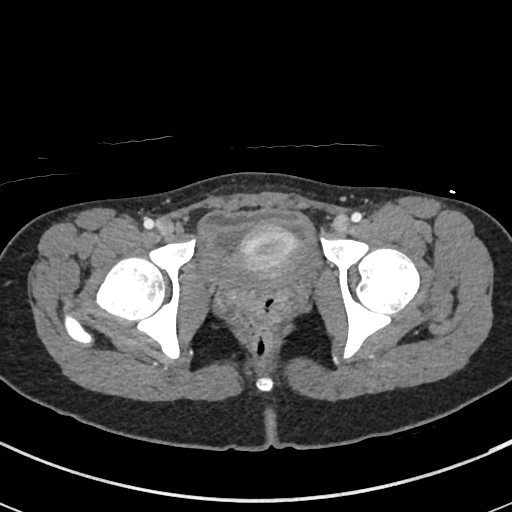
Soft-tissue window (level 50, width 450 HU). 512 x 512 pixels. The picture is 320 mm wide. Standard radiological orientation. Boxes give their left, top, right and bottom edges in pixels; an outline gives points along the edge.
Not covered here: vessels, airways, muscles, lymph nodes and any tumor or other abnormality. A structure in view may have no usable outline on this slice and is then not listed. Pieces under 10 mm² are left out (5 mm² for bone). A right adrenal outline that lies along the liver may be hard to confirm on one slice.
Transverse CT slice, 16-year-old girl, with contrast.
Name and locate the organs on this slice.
[{"structure": "right femoral head", "location": ["outline (66, 310) (71, 312) (82, 328) (92, 335) (93, 341) (91, 344) (86, 345) (79, 343) (72, 339) (66, 333) (64, 327) (64, 312)", "outline (130, 257) (142, 258) (156, 267) (165, 284) (165, 295) (160, 306) (153, 314) (140, 320) (128, 320) (116, 316) (104, 310) (95, 300) (96, 292) (111, 267)"]},
{"structure": "urinary bladder", "location": ["outline (254, 209) (284, 209) (303, 213) (310, 219) (313, 225) (315, 240) (303, 241) (299, 233) (290, 227) (281, 223) (265, 222) (242, 230) (222, 231) (217, 235) (215, 249) (204, 253) (198, 251) (197, 225) (205, 215) (212, 211) (235, 212)"]},
{"structure": "uterus and cervix", "location": ["outline (263, 224) (284, 226) (297, 238) (293, 260) (293, 310) (281, 323) (272, 323) (258, 316) (241, 317) (222, 301) (227, 266) (232, 255) (245, 235)"]},
{"structure": "rectum", "location": ["left=246, top=318, right=275, bottom=370"]},
{"structure": "left femoral head", "location": ["outline (381, 248) (394, 249) (406, 255) (419, 275) (419, 287) (416, 293) (408, 303) (394, 313) (372, 311) (364, 306) (356, 295) (356, 286) (361, 280) (358, 264) (369, 253)"]},
{"structure": "other bones", "location": ["outline (192, 239) (195, 240) (193, 253) (177, 271) (179, 295) (175, 325) (179, 355) (176, 358) (170, 358) (163, 352) (157, 341) (137, 327) (141, 320) (153, 315) (158, 310) (166, 295) (164, 277) (153, 264) (149, 254) (151, 251) (170, 243) (183, 243)", "left=257, top=379, right=272, bottom=390", "outline (322, 238) (327, 240) (349, 239) (367, 245) (367, 251) (346, 270) (347, 288) (355, 302) (360, 303) (372, 312) (387, 314) (390, 318) (389, 323) (370, 334) (348, 358) (344, 357) (348, 318) (340, 287) (339, 269) (324, 254)"]},
{"structure": "skin surface", "location": ["outline (237, 172) (273, 172) (343, 186) (414, 190) (455, 198) (490, 215) (511, 235) (510, 383) (450, 415) (394, 435) (323, 449) (263, 451) (183, 449) (119, 437) (42, 407) (1, 383) (0, 252) (26, 224) (46, 212) (71, 204) (155, 194)"]}]